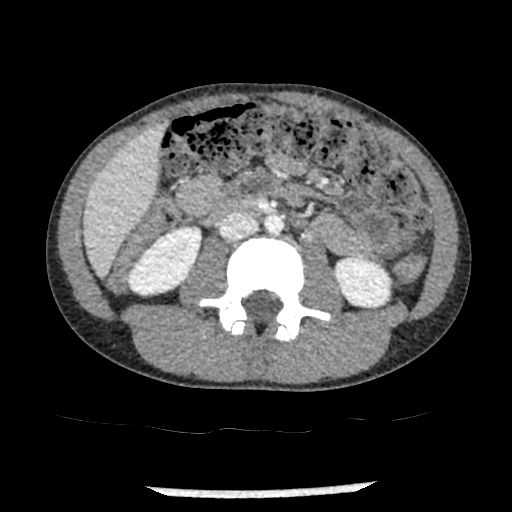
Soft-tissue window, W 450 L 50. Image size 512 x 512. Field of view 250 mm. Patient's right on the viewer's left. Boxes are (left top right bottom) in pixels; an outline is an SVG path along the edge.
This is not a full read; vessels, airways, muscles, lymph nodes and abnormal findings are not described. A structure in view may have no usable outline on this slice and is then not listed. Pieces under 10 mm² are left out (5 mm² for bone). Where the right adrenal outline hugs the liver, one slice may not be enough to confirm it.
CT, axial slice, girl, 8 years old, with intravenous contrast.
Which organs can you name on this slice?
Liver, duodenum, small intestine, large intestine, right kidney and left kidney.
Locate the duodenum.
Outline M226 201H241L253 204L259 210L260 215L257 217H253L243 210L237 209L231 211L212 225H204L199 222L200 219L211 214L220 204Z; about 1.7 cm² on this slice.
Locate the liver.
Outline M167 122L158 145V177L154 196L121 242L109 270L101 279L90 264L84 243L83 212L89 191L116 152L146 130Z; about 16.2 cm² on this slice.
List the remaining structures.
- Small intestine: outline M275 152L329 167L336 175L332 181L335 188L344 191L351 187L367 196L402 229L415 232L418 236L416 244L386 264L364 254L339 255L312 226L298 231L289 224L290 218L309 219L320 212H327L352 228L356 227L336 204L313 196L297 208H292L288 200L280 196L253 200L224 199L195 223L183 224L187 214L175 192L185 181L204 173L227 180L238 172L259 168L288 182L329 195L324 188L331 178L329 174H322L315 183L306 172L294 176L263 162L264 157Z; about 23.8 cm² on this slice
- Large intestine: outline M163 192L171 197L184 212L185 216L178 224L151 242L133 262L125 275L126 291L124 293L110 291L105 286V282L120 249L151 208L156 196Z; outline M248 100L278 102L340 116L374 132L397 153L418 180L430 206L431 230L419 231L402 226L370 195L354 187L340 169L284 150L255 156L224 172L201 167L173 179L161 177L160 145L167 128L177 116Z; (392 254 426 287); about 45.6 cm² on this slice
- Right kidney: outline M185 225H194L200 228L201 242L195 260L183 281L171 291L154 296H144L132 291L127 278L137 260L164 234Z; about 8.2 cm² on this slice
- Left kidney: (335 256 392 309); about 5.8 cm² on this slice
- Skeleton: outline M261 238L281 240L296 249L302 262L304 280L298 292L299 303L305 308L330 315L328 320L310 315L301 317L296 336L287 341L275 336L281 325L276 318L284 306L273 291L265 288L252 290L240 300L246 314L240 334H233L223 327L218 307L199 304L202 299H216L226 292L227 267L232 254L249 239Z
- Outer skin contour: outline M224 83L304 84L345 94L398 123L439 164L453 186L465 216L471 264L467 291L455 319L421 355L375 379L328 390L188 387L153 379L114 363L90 347L68 324L54 299L46 265L49 219L68 171L93 140L132 112L182 90Z